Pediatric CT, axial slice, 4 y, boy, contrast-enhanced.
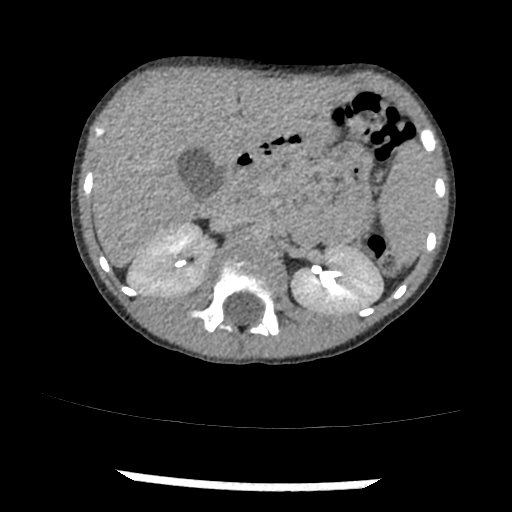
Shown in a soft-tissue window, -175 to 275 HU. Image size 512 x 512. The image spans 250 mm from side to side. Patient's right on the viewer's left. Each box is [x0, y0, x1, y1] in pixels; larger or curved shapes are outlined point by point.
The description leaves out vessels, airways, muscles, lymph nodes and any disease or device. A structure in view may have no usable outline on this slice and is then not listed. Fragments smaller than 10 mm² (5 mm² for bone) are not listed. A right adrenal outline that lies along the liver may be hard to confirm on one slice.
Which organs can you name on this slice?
Liver, right kidney, gallbladder, duodenum, pancreas, spinal canal, stomach, small intestine, left kidney, large intestine and spleen.
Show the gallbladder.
Outline 192,147 205,148 213,161 227,167 227,176 221,189 213,197 204,201 197,199 192,194 180,177 176,166 179,154 183,150.
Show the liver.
Outline 171,77 313,80 354,84 359,90 325,113 254,138 227,163 213,158 203,145 183,147 175,156 174,167 179,180 198,203 195,216 158,232 129,262 116,266 104,252 94,223 93,194 100,146 116,116 134,96 149,84.
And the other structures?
Right kidney: outline 185,223 197,226 215,243 215,251 201,282 194,291 180,297 150,297 140,294 126,281 135,257 156,235
Duodenum: outline 248,144 250,145 250,156 255,162 255,164 247,167 242,172 236,182 221,200 214,214 208,217 199,218 198,212 200,207 203,204 214,199 221,192 228,180 229,164
Pancreas: outline 273,164 277,165 271,170 268,177 268,182 260,183 255,186 255,189 259,194 259,208 256,213 252,215 221,215 218,213 221,204 238,183 246,170 255,166
Spinal canal: outline 235,292 248,293 259,299 262,305 262,311 260,316 256,320 247,324 238,324 226,316 223,310 223,302 230,294
Stomach: outline 312,121 324,121 333,125 338,131 335,141 314,151 273,163 262,164 255,160 252,153 252,146 255,142 276,132
Small intestine: outline 342,142 363,145 373,158 368,188 374,197 376,211 364,233 348,243 321,242 304,247 290,234 280,236 261,227 256,220 261,203 257,187 269,184 273,170 284,162
Left kidney: outline 331,245 353,248 374,264 381,276 383,289 373,303 348,313 322,313 304,307 295,299 291,280 299,270 311,271 325,289 333,288 340,282 343,276 342,270 325,263 322,257 325,248
Large intestine: outline 364,89 376,92 401,107 411,117 417,129 417,135 403,143 396,152 383,186 376,195 370,188 374,167 371,151 356,140 338,141 340,135 338,127 320,119; outline 372,230 376,230 383,233 387,238 393,258 393,264 399,272 395,277 385,276 373,259 364,253 361,249 361,242 363,237 369,231
Spleen: outline 411,141 419,144 429,161 433,180 432,208 427,234 420,251 410,263 399,268 394,260 392,245 380,221 378,199 399,151
Bones: [83, 173, 92, 193]; [96, 128, 103, 135]; [99, 256, 109, 271]; [121, 286, 136, 295]; outline 224,268 231,268 235,270 237,274 245,275 254,278 257,282 261,282 259,286 269,293 269,297 273,304 273,313 278,329 275,335 269,332 267,335 264,335 251,331 252,328 257,327 261,323 266,305 256,293 247,288 234,291 224,299 222,302 223,319 213,331 206,329 204,320 201,317 192,314 193,312 201,312 211,305 214,287 221,279; [221, 326, 230, 330]; [359, 308, 373, 316]; [393, 285, 406, 298]; [421, 130, 435, 151]; [426, 232, 436, 250]; [435, 178, 444, 196]
Skin surface: outline 179,55 244,58 278,64 371,64 404,80 428,108 443,134 453,168 455,208 449,243 435,277 421,296 367,341 337,355 298,363 211,362 150,341 123,321 99,292 82,261 72,226 72,172 82,131 96,105 121,78 152,60